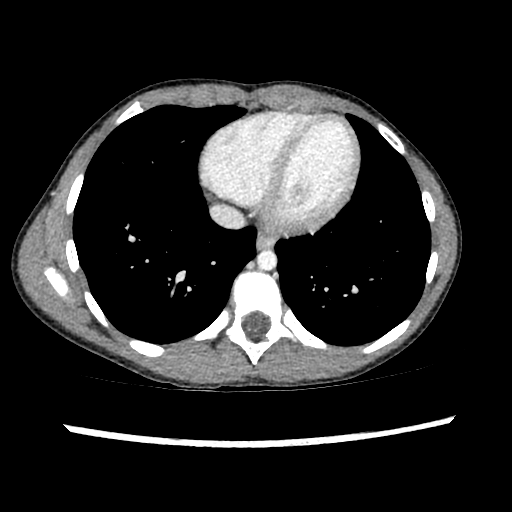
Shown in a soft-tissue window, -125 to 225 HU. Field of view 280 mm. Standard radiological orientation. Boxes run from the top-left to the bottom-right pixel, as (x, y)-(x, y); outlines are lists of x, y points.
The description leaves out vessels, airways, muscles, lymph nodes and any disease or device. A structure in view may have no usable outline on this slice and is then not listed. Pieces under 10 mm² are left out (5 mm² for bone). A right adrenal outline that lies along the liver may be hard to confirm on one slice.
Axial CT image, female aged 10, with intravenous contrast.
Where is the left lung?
Outline (350, 115) (376, 130) (409, 167) (419, 189) (429, 227) (429, 258) (421, 294) (403, 319) (370, 341) (339, 345) (309, 331) (286, 302) (280, 286) (276, 244) (281, 240) (313, 236) (351, 202) (362, 167) (362, 146) (348, 118) with a hole (353, 283) (360, 292) (343, 298) (341, 295) (348, 292).
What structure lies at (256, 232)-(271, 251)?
Esophagus.
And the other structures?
Vertebral canal: (241, 312)-(271, 340)
Right lung: outline (157, 106) (235, 106) (244, 110) (242, 115) (212, 131) (201, 144) (195, 161) (195, 179) (205, 201) (207, 215) (214, 224) (224, 230) (252, 228) (255, 231) (255, 253) (235, 274) (227, 300) (217, 316) (200, 331) (166, 343) (133, 337) (121, 331) (106, 316) (92, 294) (74, 240) (74, 209) (94, 155) (121, 124) with a hole (127, 221) (130, 232) (140, 242) (131, 244) (126, 239) (123, 227) with a hole (180, 269) (187, 272) (186, 278) (170, 299) (171, 287) (166, 285) (165, 277) (172, 277)
Heart: outline (262, 111) (332, 112) (344, 118) (355, 135) (360, 163) (352, 191) (329, 220) (311, 231) (285, 235) (265, 229) (253, 220) (248, 208) (212, 193) (200, 181) (199, 158) (210, 137) (227, 124)
Bone: outline (49, 268) (53, 268) (55, 272) (64, 280) (67, 287) (67, 291) (64, 295) (59, 294) (44, 273); (65, 240)-(78, 271); outline (79, 175) (82, 176) (79, 193) (73, 209) (68, 213) (66, 211) (67, 197) (74, 180); (85, 292)-(107, 325); (117, 102)-(142, 122); (130, 340)-(163, 356); outline (225, 310) (228, 314) (227, 323) (214, 336) (201, 340) (195, 339) (195, 337) (199, 333) (207, 328); outline (248, 272) (260, 272) (273, 279) (280, 297) (280, 323) (283, 326) (285, 325) (284, 315) (289, 310) (308, 332) (325, 344) (325, 347) (316, 348) (305, 345) (295, 336) (280, 336) (261, 354) (256, 363) (252, 363) (245, 350) (232, 341) (226, 333) (235, 318) (235, 283) (242, 274) with a hole (257, 309) (271, 318) (271, 326) (266, 334) (269, 340) (255, 344) (245, 338) (240, 322) (244, 314); outline (406, 320) (408, 320) (409, 323) (405, 331) (393, 341) (368, 353) (364, 351) (365, 348); (379, 125)-(404, 152); (422, 192)-(435, 221); (426, 252)-(438, 282)
Body surface (skin): outline (186, 78) (243, 83) (291, 80) (342, 90) (374, 109) (429, 162) (455, 206) (461, 230) (461, 251) (453, 281) (439, 309) (408, 346) (376, 368) (344, 381) (293, 389) (226, 387) (188, 390) (146, 379) (80, 347) (44, 324) (26, 306) (12, 276) (14, 244) (24, 222) (71, 149) (105, 113) (129, 95) (153, 84)